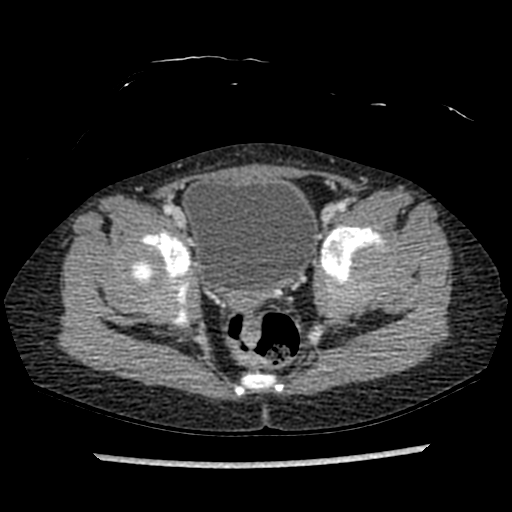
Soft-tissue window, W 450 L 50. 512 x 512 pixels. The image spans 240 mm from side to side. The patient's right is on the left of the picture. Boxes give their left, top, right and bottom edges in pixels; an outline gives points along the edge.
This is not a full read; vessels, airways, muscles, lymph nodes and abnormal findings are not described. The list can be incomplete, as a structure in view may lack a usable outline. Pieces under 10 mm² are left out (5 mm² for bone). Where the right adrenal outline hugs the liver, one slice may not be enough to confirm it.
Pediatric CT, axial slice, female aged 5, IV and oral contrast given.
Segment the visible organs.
- Right femoral head: left=134, top=265, right=149, bottom=279
- Urinary bladder: outline (204, 179) (282, 181) (307, 201) (315, 221) (316, 238) (309, 261) (298, 275) (279, 288) (251, 293) (222, 291) (205, 280) (184, 205) (188, 189)
- Rectum: outline (262, 307) (277, 308) (287, 312) (299, 324) (300, 348) (295, 359) (285, 367) (274, 369) (246, 367) (234, 360) (228, 351) (224, 335) (226, 319) (240, 310)
- Uterus and cervix: left=229, top=294, right=266, bottom=308
- Other bones: outline (162, 233) (164, 233) (170, 239) (175, 238) (186, 249) (189, 256) (189, 264) (187, 266) (187, 269) (183, 273) (178, 273) (172, 276) (166, 268) (167, 265) (164, 256) (161, 253) (161, 250) (158, 247) (158, 245) (156, 243) (152, 244) (144, 241) (144, 239) (149, 235) (159, 237); left=176, top=316, right=185, bottom=323; left=178, top=286, right=186, bottom=302; left=243, top=373, right=274, bottom=387; outline (339, 227) (357, 227) (361, 230) (369, 228) (377, 235) (378, 240) (370, 242) (364, 241) (364, 245) (357, 246) (350, 253) (349, 259) (351, 263) (348, 267) (347, 278) (342, 282) (340, 282) (334, 275) (328, 273) (321, 264) (322, 250) (325, 248) (323, 244) (330, 233)
- Outer skin contour: outline (246, 143) (298, 146) (385, 170) (423, 188) (456, 216) (491, 258) (505, 297) (501, 325) (484, 366) (457, 386) (393, 415) (311, 433) (277, 430) (210, 433) (163, 427) (102, 411) (41, 386) (26, 367) (5, 306) (12, 281) (38, 245) (81, 203) (115, 182) (203, 151)